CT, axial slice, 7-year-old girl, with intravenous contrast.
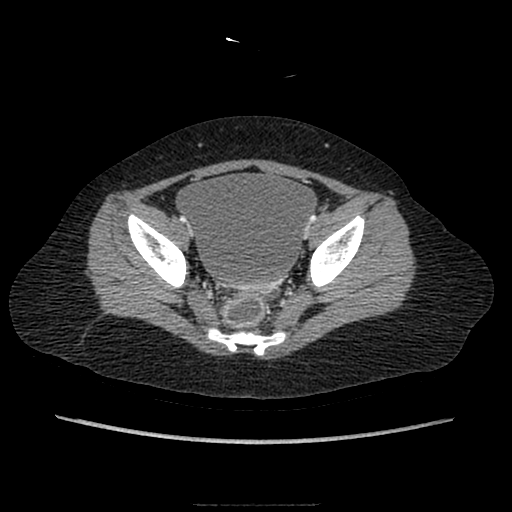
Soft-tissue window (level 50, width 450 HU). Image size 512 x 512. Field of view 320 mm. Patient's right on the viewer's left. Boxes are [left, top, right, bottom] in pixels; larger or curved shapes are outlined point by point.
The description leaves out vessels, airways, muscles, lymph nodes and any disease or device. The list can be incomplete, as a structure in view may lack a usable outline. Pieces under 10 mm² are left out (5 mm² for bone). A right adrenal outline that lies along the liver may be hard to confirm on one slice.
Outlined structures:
| Structure | Location |
|---|---|
| Urinary bladder | outline 239,173 287,178 308,187 316,197 293,264 280,280 265,286 235,287 215,280 202,262 190,224 176,205 176,196 183,187; 46.6 cm² |
| Large intestine | outline 244,292 255,292 263,298 265,303 265,315 258,323 254,325 231,328 225,323 223,319 223,308 232,298; 5.0 cm² |
| Bones | outline 131,215 139,218 160,233 171,246 177,248 182,253 185,260 186,273 181,285 173,286 168,283 142,257 130,236 128,219; outline 211,329 217,330 221,334 226,336 239,333 251,333 258,336 268,337 278,332 282,332 285,336 283,340 279,343 267,346 264,349 263,353 259,355 254,351 254,348 257,345 256,343 236,343 235,350 230,350 224,343 209,338 208,334 209,330; outline 356,216 359,216 364,221 363,233 357,251 347,265 330,282 322,286 317,286 312,281 310,274 310,263 313,253 321,243 |
| Skin surface | outline 245,115 298,120 331,132 369,152 401,178 422,206 478,253 489,270 493,296 486,312 448,363 433,371 305,397 208,397 103,377 36,351 21,339 10,316 12,284 24,264 54,230 73,199 89,182 114,164 172,132 207,120 |